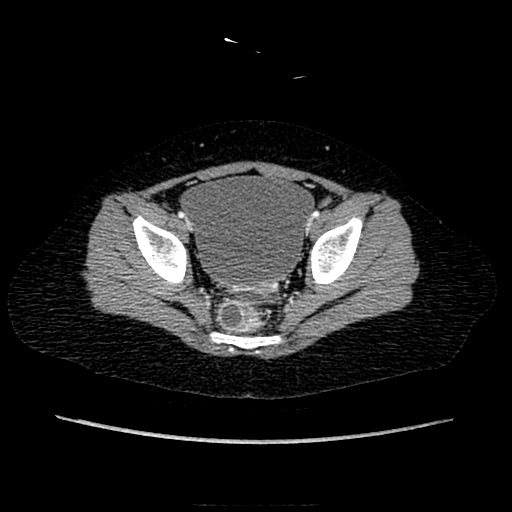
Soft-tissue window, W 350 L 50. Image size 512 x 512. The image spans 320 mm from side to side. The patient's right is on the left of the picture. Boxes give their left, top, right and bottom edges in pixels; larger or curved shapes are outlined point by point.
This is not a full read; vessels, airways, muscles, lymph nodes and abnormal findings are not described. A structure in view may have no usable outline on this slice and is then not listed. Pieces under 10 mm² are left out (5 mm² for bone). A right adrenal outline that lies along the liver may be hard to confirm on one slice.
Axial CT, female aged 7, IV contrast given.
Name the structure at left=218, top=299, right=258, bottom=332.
Rectum.
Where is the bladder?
Outline (240, 176) (289, 182) (307, 190) (313, 198) (297, 262) (283, 280) (269, 287) (233, 288) (213, 280) (202, 265) (193, 226) (180, 206) (180, 197) (189, 188).
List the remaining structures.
- Bone: outline (138, 216) (152, 225) (174, 235) (183, 246) (186, 253) (186, 267) (184, 276) (179, 282) (169, 282) (155, 272) (142, 254) (133, 228) (133, 222); outline (215, 332) (219, 334) (245, 338) (266, 338) (278, 336) (280, 339) (276, 343) (268, 343) (264, 345) (257, 345) (254, 347) (246, 348) (224, 341) (214, 341) (212, 339) (211, 334); left=311, top=217, right=361, bottom=283
- Body surface (skin): outline (232, 120) (273, 120) (296, 124) (368, 154) (385, 165) (414, 199) (480, 249) (495, 276) (495, 298) (450, 361) (432, 371) (304, 397) (273, 400) (207, 397) (98, 375) (39, 353) (18, 337) (7, 305) (12, 278) (26, 256) (61, 222) (79, 194) (112, 167) (164, 140) (200, 126)